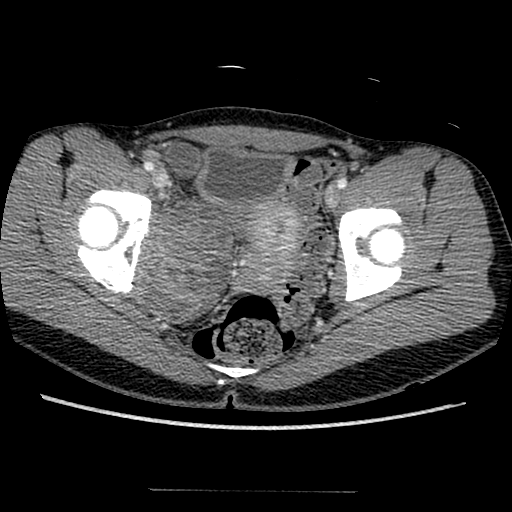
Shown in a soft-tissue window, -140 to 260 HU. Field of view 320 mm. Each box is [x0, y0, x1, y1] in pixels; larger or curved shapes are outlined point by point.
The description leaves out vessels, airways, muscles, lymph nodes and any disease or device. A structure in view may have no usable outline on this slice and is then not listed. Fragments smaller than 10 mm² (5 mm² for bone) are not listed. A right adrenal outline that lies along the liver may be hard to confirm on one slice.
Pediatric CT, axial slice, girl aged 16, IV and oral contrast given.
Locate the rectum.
Outline 252,292 262,293 272,299 297,331 298,339 292,352 283,359 264,365 217,362 195,355 188,345 190,335 219,316 235,299.
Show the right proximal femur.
Outline 93,207 100,207 109,210 116,220 116,229 113,239 109,243 102,246 96,246 87,243 82,239 78,230 78,222 81,215 86,210.
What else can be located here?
- Large intestine: outline 177,141 185,142 193,146 200,153 201,162 199,168 191,176 181,177 176,174 164,157 164,149; outline 303,156 338,159 341,164 317,185 319,210 331,233 333,246 313,296 310,313 303,324 295,326 280,308 277,296 290,281 303,233 301,211 289,195 296,163
- Urinary bladder: outline 211,147 288,155 293,160 289,181 280,194 245,207 241,217 236,217 222,204 202,195 198,189 203,153
- Uterus and cervix: outline 271,200 291,203 300,218 298,240 290,272 284,283 277,288 246,289 236,280 240,265 252,252 246,237 246,218 256,205
- Left proximal femur: outline 384,229 396,230 403,237 404,241 404,247 401,256 392,263 382,263 377,261 373,257 369,248 369,242 372,235 375,232
- Other bones: outline 100,190 138,193 145,196 151,204 148,231 140,242 140,252 131,281 132,287 127,292 116,292 96,280 78,255 79,246 88,248 91,245 98,250 109,249 124,236 128,228 129,222 123,222 111,206 90,202 90,197; outline 210,364 222,367 250,368 254,369 255,371 252,373 234,377 211,367 209,365; outline 374,207 394,210 401,221 398,224 392,223 376,227 365,238 358,236 355,239 357,253 362,257 368,257 371,262 379,266 390,268 397,265 401,269 401,274 399,279 388,288 348,301 345,298 347,274 339,239 339,223 346,212
- Skin surface: outline 219,106 300,114 368,138 432,144 468,160 488,182 510,228 510,297 492,345 457,367 398,393 348,407 309,412 260,412 234,407 197,409 152,403 96,385 24,347 14,336 1,298 0,229 1,213 12,178 30,138 41,130 64,124 96,122 132,126